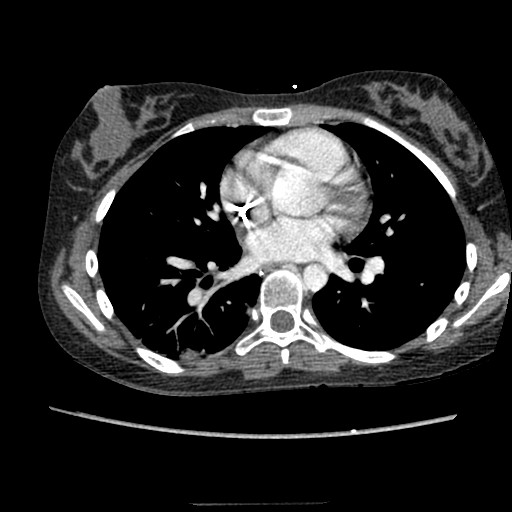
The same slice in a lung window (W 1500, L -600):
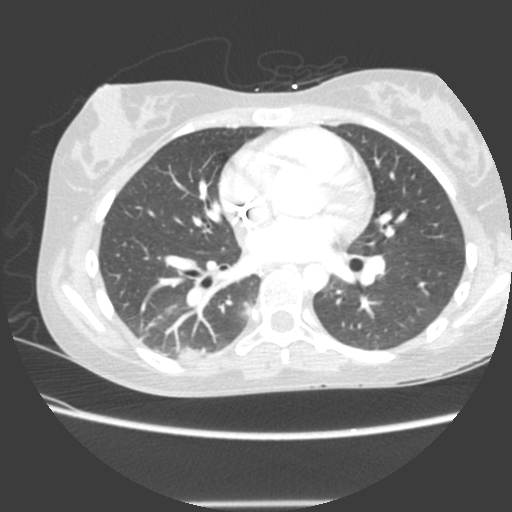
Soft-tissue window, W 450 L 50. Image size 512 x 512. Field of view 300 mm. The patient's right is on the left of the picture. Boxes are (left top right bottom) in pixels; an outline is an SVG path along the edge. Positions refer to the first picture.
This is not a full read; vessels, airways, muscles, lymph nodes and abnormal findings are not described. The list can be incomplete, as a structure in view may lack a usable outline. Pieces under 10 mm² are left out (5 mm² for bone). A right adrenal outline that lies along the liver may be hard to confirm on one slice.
CT, axial slice, 12-year-old girl, with intravenous and oral contrast.
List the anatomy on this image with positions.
- Spinal canal: (270 310 293 331)
- Right lung: outline M241 126H260L264 131L245 142L225 163L217 183L218 199L204 209L205 215L214 222H219L223 216L229 223L241 250L239 257L222 269L212 259L201 268L188 257L167 255L165 264L174 268L179 276L160 277L155 288L178 285L187 270L198 274L185 295L190 309L165 330L166 335L172 333L175 339L174 353L149 347L144 337L136 336L119 317L106 291L98 261L104 219L124 185L165 144L205 128Z with a hole M201 180L208 184V196L204 200L199 198Z with a hole M194 216L201 219V226L194 224Z; outline M253 274L259 279V287L255 300L243 303L241 313L245 318V325L238 335L214 351H208L205 347L194 349L188 345L182 346L178 337V328L193 314L197 316L193 331L196 330L198 323L202 322L212 339L216 340V334L204 316V309L219 290Z; (201 277 211 287); 76.4 cm²
- Left lung: outline M340 124H359L375 130L411 153L445 191L463 232L465 265L447 304L420 333L388 349H364L339 341L324 328L312 304L314 295L333 276L348 284L358 282L368 286L386 272V262L381 255H359L347 250L370 221L374 210V188L370 172L358 152L330 129Z with a hole M387 211L392 215L387 224L394 229L389 238L379 230L376 221Z with a hole M362 295L376 302L371 306V315L359 308Z; (350 258 363 271); 64.7 cm²
- Heart: outline M303 126L319 127L354 151L371 191L369 218L359 233L319 261L296 263L255 259L243 251L236 237L234 222L224 209L220 191L222 174L234 156L258 138Z; 55.8 cm²
- Esophagus: (259 263 277 276)
- Right breast: outline M161 83L218 88L228 100L219 109L184 119L160 134L120 166L87 204L74 208L56 202L51 194V177L58 149L94 95L108 86Z; 36.6 cm²
- Left breast: outline M371 71L425 74L437 77L447 85L477 130L495 165L501 190L496 208H480L451 168L415 137L377 116L329 105L315 97L317 89L324 84Z; 34.7 cm²
- Bones: outline M64 286H67L72 289L82 299L95 318L103 326V329H97L85 314L70 301L64 291Z; (85 251 97 276); (96 191 114 220); (97 290 112 317); outline M139 349H144L167 358L171 360L181 370L176 373H169L159 370L148 363L139 354Z; (175 124 193 135); outline M283 269L290 274L298 275L304 284L305 288L301 290L299 317L306 326L320 337L325 336L335 344L369 352H387L393 357L385 362H364L332 347L319 351L311 342L304 339H296L284 346L264 340L242 355L237 353L236 348L239 342L255 331L263 321L260 295L264 281L273 272Z with a hole M278 309H284L293 316L294 327L291 330L280 333L270 327V316Z; (253 108 291 125); (281 349 288 363); (303 310 313 322); outline M366 118L387 128L427 156L447 178L455 192L454 195L452 196L447 191L433 172L413 152L386 133L365 123L364 120Z; (427 318 447 341); outline M504 273L508 274V282L505 287L501 291L484 300L469 317L458 326H455L454 323L469 312L478 303L487 290Z; (455 282 469 304); (466 244 476 270)
- Skin surface: outline M368 70H407L442 79L473 121L496 165L501 191L510 211V302L503 314L497 338L486 355L438 377L383 387L318 386L183 397L141 391L113 381L75 361L58 344L46 324L38 296V264L47 217L50 174L60 141L86 103L100 89L116 84L192 82L261 95L306 90L340 76Z